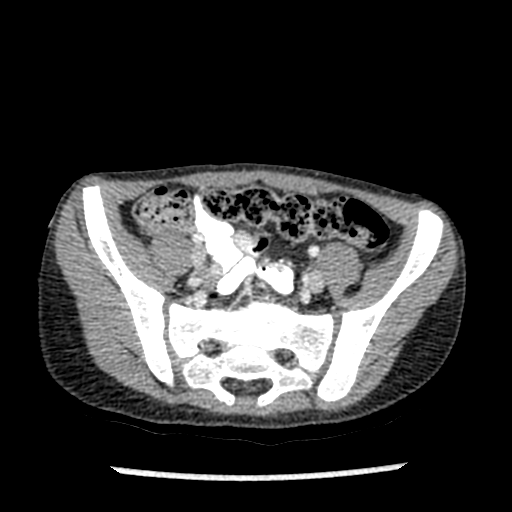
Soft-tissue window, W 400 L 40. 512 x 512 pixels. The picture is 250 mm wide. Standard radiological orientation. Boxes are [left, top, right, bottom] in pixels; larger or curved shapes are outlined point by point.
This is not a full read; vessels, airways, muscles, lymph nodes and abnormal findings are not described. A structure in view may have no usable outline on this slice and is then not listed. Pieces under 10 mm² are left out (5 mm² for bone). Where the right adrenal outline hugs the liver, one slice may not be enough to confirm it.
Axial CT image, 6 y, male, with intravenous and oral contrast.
Outlined structures:
Small intestine: outline 196,195 201,207 211,218 246,230 268,232 271,235 271,258 285,262 289,266 293,281 291,293 281,295 254,274 246,277 231,293 225,293 218,287 223,269 219,263 209,258 204,235 196,226; 10.7 cm². The large intestine is at outline 164,182 192,190 258,186 310,196 346,194 375,207 389,219 393,228 386,244 374,251 363,251 351,244 335,241 295,243 259,227 215,217 208,212 201,194 196,191 192,194 195,216 190,227 156,230 138,222 131,208 148,186; [202, 287, 223, 307]; 26.0 cm². Bones: outline 96,185 99,186 106,221 121,259 135,277 164,297 161,305 164,320 162,337 170,361 170,383 159,379 150,369 127,300 91,244 85,221 83,189; outline 173,303 193,311 216,314 240,314 254,303 278,305 306,317 327,314 333,325 331,339 324,361 316,370 299,365 296,354 286,347 266,351 279,366 287,370 297,368 309,376 309,387 283,392 269,403 259,405 258,398 273,386 270,378 222,376 218,380 219,385 234,397 228,405 211,390 192,387 188,383 183,373 184,365 194,357 179,357 169,340 169,307 with a hole 208,337 227,341 231,349 213,359 202,354 196,356 196,344; outline 420,210 429,210 442,222 435,253 426,268 397,295 384,312 365,348 355,380 346,394 332,401 321,398 318,395 318,386 332,362 343,318 352,310 374,305 393,286 412,250. The skin surface is at outline 241,162 310,168 378,184 428,198 450,215 465,252 463,314 449,355 420,389 388,408 352,421 258,430 140,421 92,407 55,381 44,363 39,344 37,275 48,225 67,189 80,178 97,172.